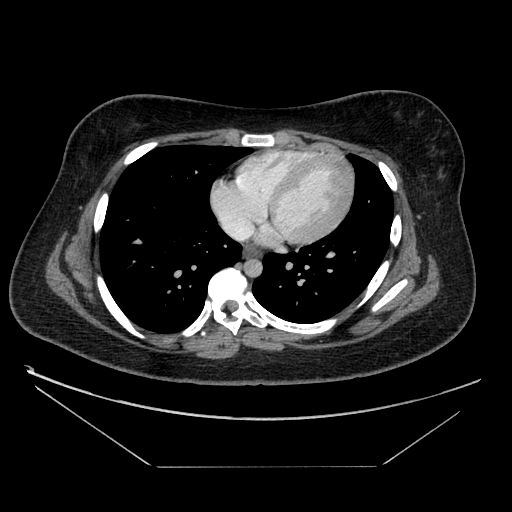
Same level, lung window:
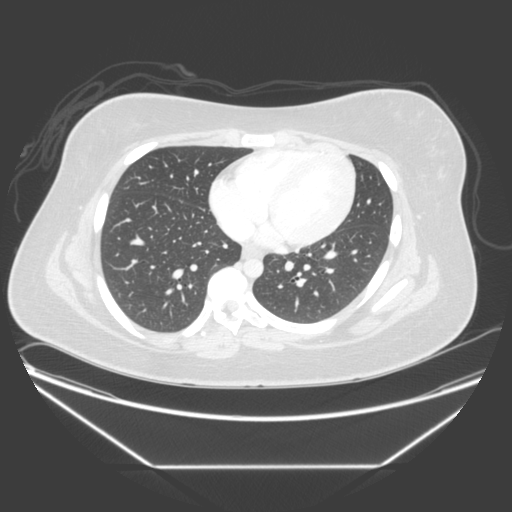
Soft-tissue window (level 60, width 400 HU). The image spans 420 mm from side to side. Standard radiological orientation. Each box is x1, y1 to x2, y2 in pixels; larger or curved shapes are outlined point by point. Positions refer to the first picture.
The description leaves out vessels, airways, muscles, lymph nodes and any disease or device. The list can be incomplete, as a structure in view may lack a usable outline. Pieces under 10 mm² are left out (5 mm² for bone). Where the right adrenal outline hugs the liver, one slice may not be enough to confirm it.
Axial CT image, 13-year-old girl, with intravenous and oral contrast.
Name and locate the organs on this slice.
| Organ or tissue | Where |
|---|---|
| Spinal canal | x1=227 y1=300 x2=238 y2=311 |
| Right lung | outline [165, 146, 230, 146, 251, 151, 218, 174, 211, 183, 208, 198, 209, 209, 217, 225, 241, 247, 241, 255, 232, 265, 222, 267, 209, 278, 199, 314, 186, 327, 172, 332, 153, 331, 134, 322, 112, 296, 100, 262, 100, 234, 116, 183, 132, 163] with a hole [136, 237, 143, 243, 132, 244, 131, 241] with a hole [193, 263, 197, 266, 195, 270, 189, 268] with a hole [177, 269, 182, 270, 182, 275, 176, 279, 172, 274] |
| Left lung | outline [351, 154, 373, 164, 391, 192, 393, 215, 385, 253, 361, 292, 336, 313, 312, 323, 283, 319, 269, 311, 252, 292, 254, 281, 264, 269, 262, 260, 269, 253, 297, 253, 340, 225, 354, 199, 356, 173, 349, 158] with a hole [331, 249, 336, 254, 328, 259, 324, 256] with a hole [287, 261, 294, 264, 290, 270, 285, 268] with a hole [300, 277, 306, 280, 302, 286, 295, 283] |
| Heart | outline [274, 147, 339, 153, 346, 158, 353, 172, 351, 202, 341, 221, 314, 241, 286, 251, 269, 250, 232, 237, 220, 226, 210, 204, 210, 191, 218, 177, 226, 175, 230, 167, 241, 159] |
| Esophagus | x1=243 y1=247 x2=263 y2=258 |
| Right breast | outline [136, 95, 207, 103, 213, 109, 215, 122, 209, 129, 145, 138, 123, 152, 99, 175, 80, 175, 68, 169, 64, 153, 76, 126, 104, 104] |
| Left breast | outline [376, 91, 421, 96, 448, 119, 459, 140, 463, 158, 461, 183, 452, 197, 437, 202, 418, 201, 407, 192, 397, 163, 386, 152, 369, 145, 304, 131, 296, 123, 294, 113, 299, 107] |
| Skeleton | x1=94 y1=194 x2=107 y2=230; outline [98, 278, 102, 279, 109, 294, 118, 308, 128, 320, 131, 326, 142, 337, 135, 335, 126, 329, 107, 308, 98, 287]; outline [151, 142, 154, 142, 156, 144, 135, 160, 129, 163, 125, 163, 125, 159, 129, 153, 134, 149]; outline [228, 268, 239, 270, 245, 278, 246, 286, 242, 293, 245, 295, 250, 292, 255, 300, 274, 316, 294, 324, 315, 324, 327, 320, 333, 320, 333, 324, 319, 333, 302, 334, 279, 329, 269, 323, 259, 327, 243, 317, 237, 332, 234, 334, 215, 319, 212, 310, 198, 330, 191, 335, 185, 335, 184, 331, 202, 313, 206, 301, 212, 302, 208, 293, 210, 280] with a hole [227, 299, 235, 300, 239, 306, 232, 313, 237, 318, 234, 322, 225, 321, 225, 314, 220, 310, 221, 305]; x1=242 y1=134 x2=274 y2=145; outline [384, 262, 388, 263, 388, 267, 381, 283, 375, 291, 360, 305, 359, 304, 366, 295, 371, 280]; outline [403, 280, 406, 280, 407, 283, 389, 301, 376, 310, 372, 309, 374, 305, 393, 286]; outline [380, 162, 386, 165, 393, 174, 396, 181, 395, 189, 392, 189, 390, 187, 382, 174, 379, 166]; x1=390 y1=216 x2=401 y2=244 |
| Outer skin contour | outline [370, 90, 403, 90, 427, 98, 451, 122, 463, 149, 465, 167, 459, 201, 475, 268, 475, 299, 463, 328, 436, 351, 386, 373, 337, 383, 288, 387, 204, 387, 154, 381, 102, 367, 32, 335, 14, 317, 8, 288, 20, 246, 58, 175, 71, 132, 100, 104, 130, 94, 159, 94, 244, 108, 287, 108] |